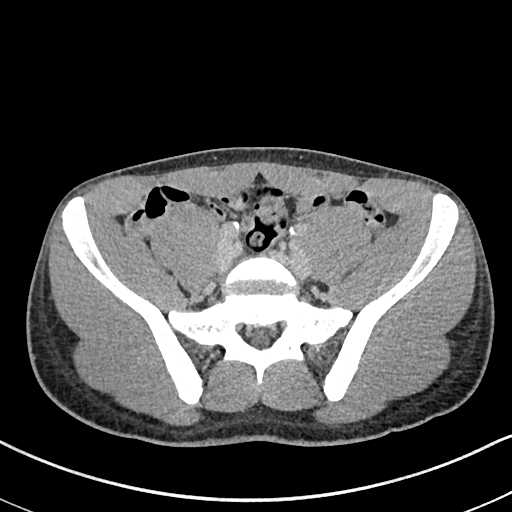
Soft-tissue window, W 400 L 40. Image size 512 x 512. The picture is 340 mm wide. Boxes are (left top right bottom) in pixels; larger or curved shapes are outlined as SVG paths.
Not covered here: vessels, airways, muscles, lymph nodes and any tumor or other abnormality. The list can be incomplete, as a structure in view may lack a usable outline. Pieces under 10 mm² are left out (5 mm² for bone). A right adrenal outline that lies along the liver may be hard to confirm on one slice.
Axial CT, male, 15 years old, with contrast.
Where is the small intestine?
Outline M245 190L249 193V200L247 204L242 209L239 210L231 208L220 201L218 198L221 195L237 194Z; outline M322 192L325 193L330 199L327 204L319 209L304 214L296 213V202L299 198L313 196Z.
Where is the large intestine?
Outline M160 183L170 184L186 190L190 193L191 198L182 204H172L167 213L161 219L152 224L145 235L137 237L128 236L124 227L126 218L141 203L147 190Z; (207 200 225 220); outline M263 186H272L280 188L283 191L288 223L285 231L265 250L254 253L245 246L244 235L249 224L255 193Z; outline M354 187H360L367 190L376 200L385 218V225L383 227L367 224L364 221V211L357 203L352 201L344 202L342 200L344 195Z.
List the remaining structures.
Bones: outline M75 197L83 199L92 238L105 264L129 290L160 311L193 364L201 380L202 389L194 404L185 402L179 396L145 319L106 287L73 250L63 228L62 212Z; outline M230 293H293L300 302L322 309L340 307L349 310L352 316L324 341L317 344L302 342L300 360L287 358L270 364L258 383L253 365L235 359L226 360V350L221 344H201L176 329L168 318L172 310L201 312L223 303Z with a hole M278 320H284L286 328L270 348L261 351L249 346L234 329L238 322L265 325Z; outline M258 257L274 259L280 263L291 274L296 282L295 285L290 286L287 283L281 281L276 282L273 279H239L226 285V279L229 273L238 264L245 260Z; outline M438 193L446 195L457 207L458 217L449 243L424 278L380 316L372 328L343 396L336 401L330 400L324 391L325 379L348 332L360 311L391 289L410 270L428 234L433 197Z
Skin surface: outline M238 146H281L330 152L425 176L457 195L479 235L494 303L493 337L487 365L477 387L463 403L416 427L359 443L306 447L247 441L205 447H171L100 431L65 412L44 392L34 375L28 354L26 310L44 234L61 200L82 182L113 170L191 152Z